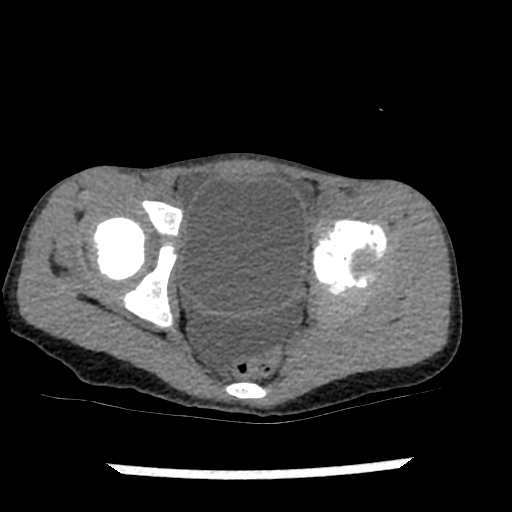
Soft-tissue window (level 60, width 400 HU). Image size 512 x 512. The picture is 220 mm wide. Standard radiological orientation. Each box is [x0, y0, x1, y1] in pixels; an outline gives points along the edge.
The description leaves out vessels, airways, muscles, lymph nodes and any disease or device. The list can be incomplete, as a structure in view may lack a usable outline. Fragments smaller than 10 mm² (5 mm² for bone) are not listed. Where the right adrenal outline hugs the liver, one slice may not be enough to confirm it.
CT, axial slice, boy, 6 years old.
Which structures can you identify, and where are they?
| Structure | Location |
|---|---|
| Right femoral head | outline 110,218 132,220 139,226 145,237 143,263 133,275 124,279 113,278 102,273 93,256 92,243 96,230 101,222 |
| Urinary bladder | outline 238,176 279,178 292,185 302,197 309,229 308,263 303,285 287,303 263,313 211,314 186,308 178,283 178,256 186,213 201,185 217,178 |
| Rectum | [230, 343, 283, 381] |
| Other bones | outline 166,245 170,245 173,248 172,252 176,257 166,286 171,323 167,326 161,326 129,310 125,306 124,298 127,293 134,290 142,280 156,268 160,249; [142, 201, 181, 235]; [226, 383, 265, 398]; outline 342,220 377,225 381,228 386,242 379,257 376,250 367,243 363,248 356,249 351,254 349,270 356,281 366,276 364,287 347,286 342,291 333,293 329,289 331,286 321,282 316,275 314,251 320,240 330,238 329,233 334,230 336,222 |
| Skin surface | outline 230,152 273,156 361,179 393,180 413,188 433,205 445,225 455,254 462,314 457,348 451,360 436,375 410,387 314,411 281,417 254,417 184,407 142,393 88,383 16,331 1,305 4,301 1,277 30,213 53,186 96,166 158,166 |